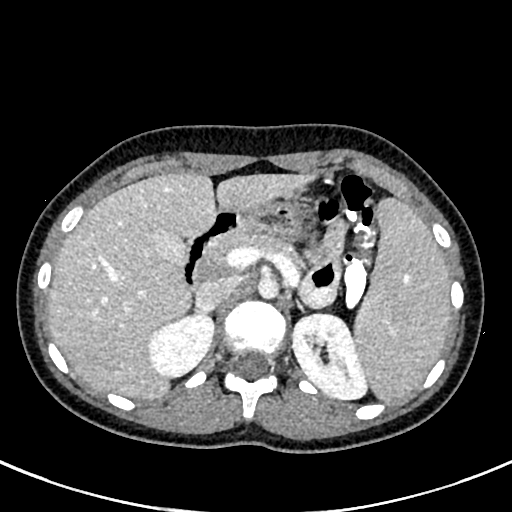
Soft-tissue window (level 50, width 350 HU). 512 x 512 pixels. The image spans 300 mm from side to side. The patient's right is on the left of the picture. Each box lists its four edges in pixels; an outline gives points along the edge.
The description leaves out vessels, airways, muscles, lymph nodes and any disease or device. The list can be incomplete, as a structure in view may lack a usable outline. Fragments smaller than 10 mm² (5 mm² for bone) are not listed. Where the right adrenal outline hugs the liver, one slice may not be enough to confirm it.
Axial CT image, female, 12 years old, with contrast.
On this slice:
[{"structure": "liver", "location": ["outline (167, 172) (207, 177) (213, 187) (215, 214) (207, 227) (188, 238) (164, 225) (149, 231) (151, 243) (158, 254) (181, 267) (181, 276) (192, 302) (185, 313) (160, 324) (147, 341) (147, 364) (155, 373) (167, 378) (170, 387) (161, 395) (146, 400) (101, 391) (82, 380) (52, 339) (46, 316) (54, 265) (67, 234) (91, 207) (107, 195) (149, 176)", "left=216, top=174, right=317, bottom=211"]},
{"structure": "right kidney", "location": ["outline (198, 313) (205, 314) (213, 323) (213, 335) (203, 357) (194, 367) (182, 375) (168, 377) (156, 372) (150, 366) (147, 358) (147, 347) (153, 333) (163, 324)"]},
{"structure": "gallbladder", "location": ["left=151, top=227, right=189, bottom=265"]},
{"structure": "duodenum", "location": ["outline (190, 249) (202, 251) (204, 253) (199, 260) (195, 270) (195, 279) (197, 282) (197, 287) (193, 291) (191, 291) (188, 287) (182, 272) (183, 267) (188, 262) (190, 256)"]},
{"structure": "stomach", "location": ["outline (271, 202) (291, 202) (298, 207) (301, 212) (302, 223) (294, 236) (277, 238) (255, 231) (234, 230) (213, 239) (200, 250) (189, 246) (189, 240) (207, 229) (214, 222) (217, 213) (236, 213)"]},
{"structure": "pancreas", "location": ["outline (234, 232) (259, 234) (267, 238) (291, 244) (305, 261) (304, 271) (302, 272) (284, 253) (254, 245) (243, 245) (233, 247) (225, 254) (226, 261) (240, 270) (238, 273) (207, 281) (199, 281) (197, 278) (198, 267) (208, 248) (214, 241)"]},
{"structure": "spinal canal", "location": ["left=236, top=350, right=267, bottom=380"]},
{"structure": "left kidney", "location": ["outline (312, 314) (332, 315) (345, 324) (366, 379) (367, 389) (361, 397) (329, 397) (315, 387) (304, 373) (295, 356) (292, 338) (296, 323)"]},
{"structure": "left adrenal gland", "location": ["left=295, top=297, right=305, bottom=312"]},
{"structure": "small intestine", "location": ["outline (331, 192) (335, 193) (339, 200) (347, 231) (340, 257) (339, 282) (334, 299) (325, 307) (313, 309) (305, 305) (299, 294) (300, 283) (307, 269) (303, 250) (312, 230) (314, 203)"]},
{"structure": "large intestine", "location": ["outline (345, 172) (355, 172) (363, 176) (377, 194) (373, 205) (378, 232) (377, 246) (365, 289) (352, 310) (347, 309) (342, 302) (342, 260) (352, 237) (353, 228) (344, 211) (336, 186) (338, 177)"]},
{"structure": "spleen", "location": ["outline (389, 197) (413, 210) (437, 244) (449, 276) (450, 317) (439, 357) (424, 380) (409, 395) (388, 402) (378, 398) (370, 388) (353, 338) (353, 326) (370, 285) (378, 252) (381, 234) (375, 207) (380, 200)"]},
{"structure": "bones", "location": ["left=38, top=264, right=50, bottom=287", "left=49, top=345, right=67, bottom=371", "left=62, top=208, right=81, bottom=231", "left=108, top=394, right=133, bottom=409", "left=186, top=372, right=205, bottom=387", "left=226, top=302, right=285, bottom=352", "outline (229, 374) (241, 378) (250, 383) (272, 376) (275, 379) (275, 386) (270, 391) (262, 393) (258, 397) (252, 415) (247, 417) (244, 415) (242, 396) (239, 392) (230, 389) (226, 385) (226, 377)", "left=300, top=381, right=315, bottom=393", "left=357, top=405, right=382, bottom=419", "left=425, top=361, right=443, bottom=386", "left=434, top=225, right=449, bottom=246", "left=451, top=283, right=463, bottom=306"]},
{"structure": "skin surface", "location": ["outline (308, 123) (354, 126) (390, 141) (435, 181) (467, 224) (483, 276) (483, 318) (473, 358) (452, 396) (427, 420) (404, 433) (364, 447) (332, 453) (286, 453) (253, 445) (194, 449) (147, 443) (92, 425) (57, 401) (39, 381) (28, 361) (16, 312) (16, 285) (22, 255) (37, 219) (51, 200) (108, 149) (142, 132) (192, 124) (277, 126)"]}]